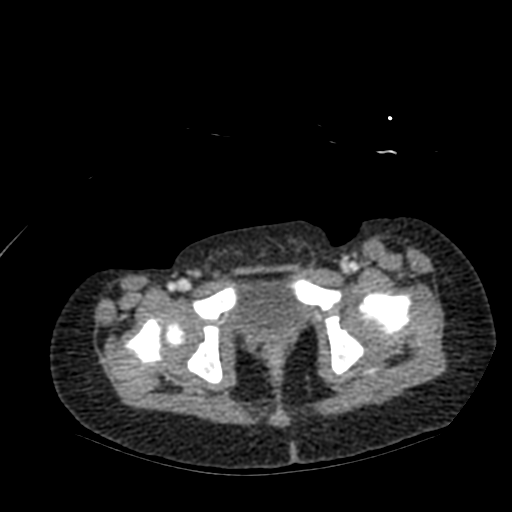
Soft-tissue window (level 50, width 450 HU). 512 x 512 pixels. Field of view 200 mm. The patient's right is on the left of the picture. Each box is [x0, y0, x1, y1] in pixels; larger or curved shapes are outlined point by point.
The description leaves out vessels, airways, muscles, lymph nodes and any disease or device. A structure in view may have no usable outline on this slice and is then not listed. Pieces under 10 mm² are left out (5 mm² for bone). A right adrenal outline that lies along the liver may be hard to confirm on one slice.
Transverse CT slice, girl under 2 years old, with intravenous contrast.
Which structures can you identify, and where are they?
Right proximal femur: outline 149,319 154,319 160,330 159,353 161,359 142,363 136,357 135,352 131,349 126,348 124,345 140,331 146,321; [166, 323, 184, 345]. Urinary bladder: outline 255,284 278,284 289,287 302,310 302,322 297,327 283,332 247,333 242,331 235,321 239,292 243,288. The rectum is at [262, 346, 284, 377]. Left proximal femur at outline 370,293 389,296 406,293 411,300 407,310 407,323 400,330 392,333 375,332 365,327 360,317 359,305 363,298. Other bones: outline 208,325 215,326 218,329 218,357 222,377 217,383 209,382 196,373 190,371 187,363 195,353 199,345 204,341 205,336 203,329 205,326; outline 229,287 232,288 234,291 235,303 227,311 221,312 216,319 204,319 195,311 193,304 196,301 208,298 219,291; outline 301,279 328,290 338,291 340,293 339,300 335,302 327,310 322,309 319,305 316,304 312,305 302,302 297,297 295,289 293,287 293,284; outline 331,316 337,316 339,318 339,327 345,330 363,348 363,353 345,371 340,374 337,374 332,369 331,365 331,348 325,321. Skin surface at outline 386,216 419,218 446,235 475,268 493,315 496,340 487,365 465,403 441,429 340,465 312,469 293,466 276,472 251,469 219,474 208,469 185,469 147,461 118,451 82,426 59,400 49,370 52,329 70,294 92,273 109,267 166,266 189,244 235,228 303,220 320,227 333,241 341,242 365,220.